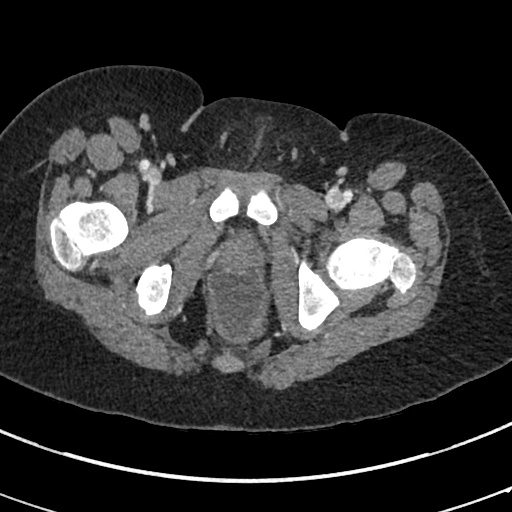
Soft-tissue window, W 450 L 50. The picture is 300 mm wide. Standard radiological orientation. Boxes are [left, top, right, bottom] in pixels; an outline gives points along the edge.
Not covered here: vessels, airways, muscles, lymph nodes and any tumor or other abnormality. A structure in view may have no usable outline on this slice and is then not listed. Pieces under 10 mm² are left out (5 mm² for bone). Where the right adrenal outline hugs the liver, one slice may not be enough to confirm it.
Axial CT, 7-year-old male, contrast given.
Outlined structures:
Right proximal femur: outline 73,202 112,204 125,218 128,232 118,245 93,253 83,253 80,265 76,269 67,269 55,255 50,227 61,210
Rectum: outline 226,269 255,271 267,282 268,308 263,330 254,339 242,344 233,344 222,339 212,317 208,278 213,272
Urinary bladder: [227, 228, 258, 251]
Left proximal femur: outline 356,238 374,239 406,253 416,268 412,285 406,291 400,292 388,276 366,287 355,289 338,287 326,269 328,256 340,244
Other bones: [136, 264, 171, 315]; [210, 188, 238, 221]; [247, 191, 277, 225]; [298, 262, 338, 330]
Skin surface: outline 121,64 162,66 180,71 213,99 243,97 294,104 336,123 367,113 398,114 430,124 457,140 482,166 510,205 510,365 434,401 389,417 315,431 267,434 165,429 127,417 83,411 1,380 1,128 55,83 84,70